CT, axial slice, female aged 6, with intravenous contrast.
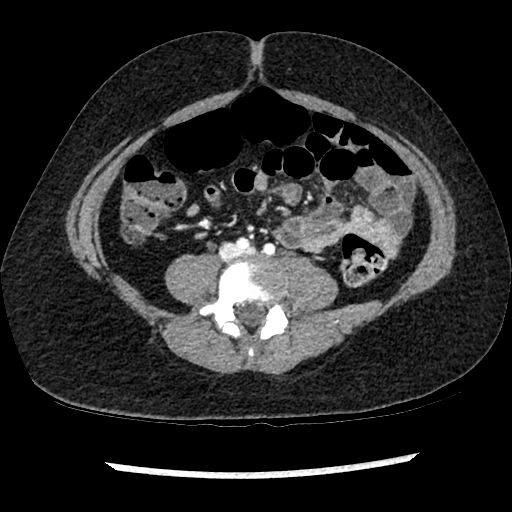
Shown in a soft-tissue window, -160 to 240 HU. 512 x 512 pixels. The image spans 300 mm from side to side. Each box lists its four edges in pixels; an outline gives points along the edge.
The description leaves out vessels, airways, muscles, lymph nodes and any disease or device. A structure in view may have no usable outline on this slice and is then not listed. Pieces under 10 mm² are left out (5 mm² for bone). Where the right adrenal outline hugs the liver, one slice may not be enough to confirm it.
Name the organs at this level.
Small intestine and large intestine.
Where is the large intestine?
Outline (135, 153) (149, 157) (159, 171) (168, 169) (179, 175) (187, 186) (187, 199) (177, 212) (156, 227) (143, 245) (130, 247) (122, 241) (118, 233) (119, 203) (123, 167); outline (259, 85) (269, 85) (285, 98) (308, 109) (310, 125) (298, 139) (281, 146) (246, 142) (228, 166) (206, 173) (190, 173) (167, 161) (162, 151) (162, 139) (170, 126) (183, 118) (221, 108); outline (347, 232) (356, 233) (372, 242) (382, 249) (390, 260) (386, 269) (379, 276) (357, 287) (348, 287) (344, 283) (340, 269) (340, 241) (341, 237); 48.7 cm².
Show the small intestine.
Outline (208, 184) (217, 186) (222, 192) (222, 200) (220, 204) (217, 206) (213, 206) (208, 203) (203, 196) (203, 188); outline (314, 110) (333, 114) (378, 135) (413, 171) (418, 188) (415, 224) (393, 260) (380, 244) (353, 230) (344, 231) (335, 246) (317, 254) (290, 249) (275, 240) (271, 230) (277, 223) (294, 214) (309, 212) (319, 204) (323, 183) (317, 175) (301, 183) (303, 189) (295, 205) (285, 201) (280, 188) (244, 194) (233, 186) (231, 175) (237, 168) (255, 167) (267, 150) (290, 146) (300, 140) (314, 122); 55.8 cm².
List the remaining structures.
- Bones: outline (241, 262) (250, 266) (250, 281) (265, 292) (267, 298) (263, 300) (259, 298) (245, 299) (236, 302) (232, 306) (234, 315) (233, 322) (239, 331) (237, 335) (232, 335) (222, 329) (213, 313) (203, 314) (201, 313) (201, 310) (205, 306) (217, 301) (223, 275) (232, 265); outline (274, 306) (280, 307) (286, 318) (287, 323) (280, 333) (274, 334) (266, 338) (262, 338) (261, 331) (266, 323) (266, 317) (269, 311)
- Skin surface: outline (214, 31) (251, 37) (277, 32) (311, 32) (353, 42) (403, 70) (450, 120) (491, 191) (510, 240) (511, 255) (510, 298) (498, 333) (483, 357) (460, 378) (421, 399) (376, 411) (235, 421) (146, 421) (101, 415) (60, 401) (34, 381) (16, 343) (1, 298) (1, 254) (20, 214) (69, 127) (109, 77) (135, 57) (160, 44)